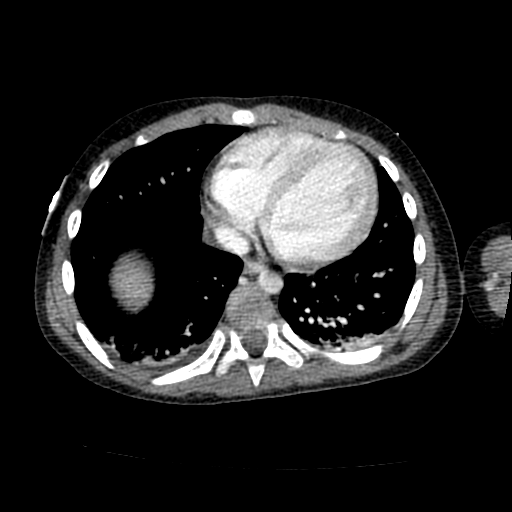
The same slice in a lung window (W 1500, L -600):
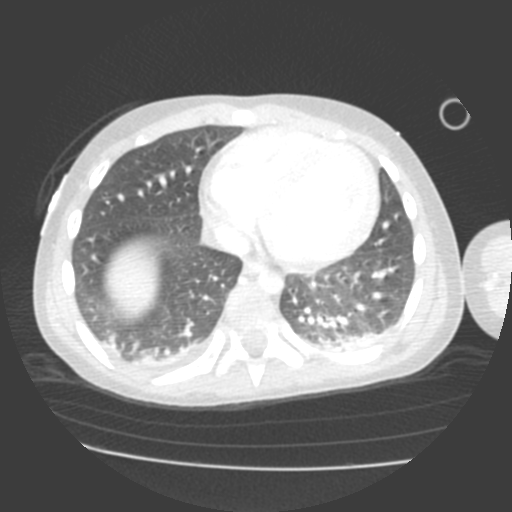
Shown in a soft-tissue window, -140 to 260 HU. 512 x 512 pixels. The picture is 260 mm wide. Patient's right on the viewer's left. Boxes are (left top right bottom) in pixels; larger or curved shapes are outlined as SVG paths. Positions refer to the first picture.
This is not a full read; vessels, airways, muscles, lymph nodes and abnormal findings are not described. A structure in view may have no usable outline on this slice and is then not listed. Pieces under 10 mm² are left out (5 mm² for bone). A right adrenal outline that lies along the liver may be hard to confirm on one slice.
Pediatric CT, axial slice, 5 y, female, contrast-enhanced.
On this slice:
The spinal canal is at (242 328 266 352). Right lung at outline M208 125L238 126L242 130L211 156L201 172L197 190L201 218L199 242L236 256L241 261V270L225 295L221 313L206 337H192L194 323L188 317L178 334L187 341L177 349L140 348L137 339L126 350L123 343H117L114 331L107 329L103 338L96 336L76 300L72 245L80 230L84 208L110 167L123 154L166 134Z with a hole M137 239L154 243L159 271L158 294L153 306L137 320L109 319L106 313L109 299L104 287L105 270L116 251Z. Left lung: outline M381 169L395 186L413 232V281L401 313L396 321L379 332L363 324L359 331L352 332L348 329L350 311L345 315H330L320 311L313 313L306 306L297 318L305 331L296 332L280 311V296L286 277L300 276L314 290L319 285L318 276L325 280L329 277L324 272L326 268L350 256L368 238L380 210L378 173Z with a hole M389 266L394 270L383 278L371 276L375 270Z. Heart: outline M275 128L301 130L344 142L360 150L369 160L375 174V213L367 234L349 253L319 264L286 263L256 244L212 205V173L225 148L244 135Z. The esophagus is at (249 265 260 273). Liver at (109 254 154 312). The bones are at (62 261 74 293); (67 210 80 237); outline M79 323L82 324L88 330L92 337L104 351L106 357L105 358L110 363L112 366L111 367H108L102 363L88 349L78 333L77 325Z; (90 156 109 187); (135 137 143 145); outline M217 330L224 335V341L220 349L221 352L227 350L231 345L230 336L231 332H233L240 337V344L247 353V356L244 359L235 358L231 360L222 373H218V363L220 360L218 356L211 368L205 373H200L173 383L156 384L154 382L157 378L186 366L201 356L208 348Z; (232 110 255 123); (249 365 263 385); outline M272 323L276 324L277 326L278 337L301 357L302 362L300 366L294 367L287 364L282 359L276 356L264 355V350L267 347L268 343V326Z; outline M285 323L308 346L309 348L306 351L307 354L300 350L283 334L281 330Z; (330 346 380 364); (336 132 343 137); (379 156 398 180); outline M418 280H421L422 282V292L420 294V298L414 312L403 326L402 323L406 316L405 307L412 289Z; (403 193 416 218); (414 235 425 262). Skin surface: outline M196 96H308L346 104L386 124L423 167L453 233L461 242H468L494 226L510 227V304L500 322L494 327H486L465 319L430 361L404 375L352 387L270 399L213 405L160 403L118 393L81 375L46 340L34 305L38 250L52 199L86 147L113 122L150 104Z.